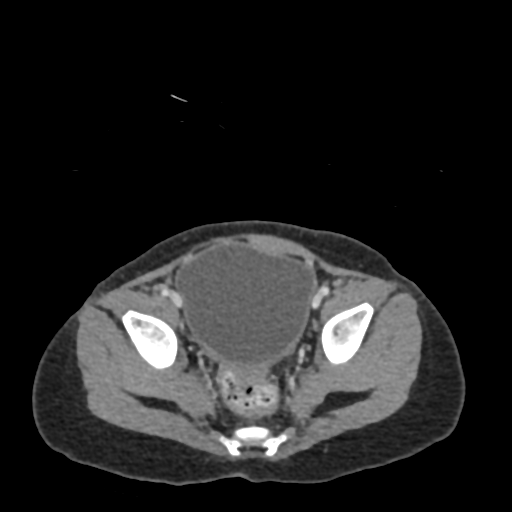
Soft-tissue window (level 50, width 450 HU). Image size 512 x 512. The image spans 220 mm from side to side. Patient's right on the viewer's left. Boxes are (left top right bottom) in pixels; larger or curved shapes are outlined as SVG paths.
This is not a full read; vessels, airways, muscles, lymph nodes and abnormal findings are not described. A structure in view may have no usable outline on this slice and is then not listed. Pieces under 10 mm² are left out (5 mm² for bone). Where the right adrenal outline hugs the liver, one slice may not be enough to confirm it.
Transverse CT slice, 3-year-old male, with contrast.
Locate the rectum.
Outline M220 362L244 367L247 372L256 376H274L279 388L276 410L271 415L258 418H247L231 410L223 400L218 388L217 374Z; 4.8 cm².
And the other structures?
Urinary bladder: outline M227 241L288 256L307 264L314 272L317 288L303 330L287 352L270 365L246 366L221 359L197 341L188 325L182 297L175 286L178 268L211 245Z; 24.7 cm²
Large intestine: (247 367 271 375)
Bones: outline M130 310L157 318L173 331L177 348L174 360L170 365L163 368H156L140 354L122 320V317Z; (220 437 239 455); (236 427 267 439); (263 435 286 455); outline M363 303L369 304L373 311L358 348L346 361L336 364L331 362L325 354L322 345V331L324 326L335 315Z
Skin surface: outline M240 220L284 222L349 236L376 250L425 294L452 334L464 375L463 406L455 426L445 437L398 461L328 481L282 483L223 479L187 485L139 481L108 473L65 457L44 440L32 408L38 364L55 333L96 286L112 272L174 234L204 224Z